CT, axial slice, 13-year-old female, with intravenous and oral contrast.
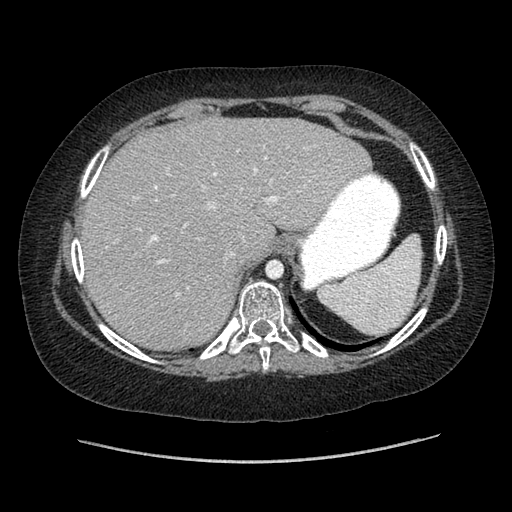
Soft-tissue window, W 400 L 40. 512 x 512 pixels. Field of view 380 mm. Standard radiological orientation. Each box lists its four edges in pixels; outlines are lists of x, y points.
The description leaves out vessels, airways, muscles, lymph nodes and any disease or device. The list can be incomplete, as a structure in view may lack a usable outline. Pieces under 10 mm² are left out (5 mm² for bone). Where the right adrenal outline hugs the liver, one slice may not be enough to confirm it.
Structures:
Vertebral canal: left=253, top=321, right=272, bottom=335
Left lung: outline (316, 335) (319, 335) (326, 340) (336, 344) (355, 348) (348, 350) (333, 347) (324, 344)
Esophagus: left=273, top=233, right=292, bottom=255
Liver: outline (214, 116) (296, 118) (313, 122) (356, 142) (367, 152) (371, 163) (340, 184) (309, 227) (297, 231) (274, 231) (268, 253) (243, 272) (233, 305) (209, 340) (182, 350) (148, 349) (120, 334) (91, 297) (82, 247) (86, 205) (105, 166) (132, 137) (163, 124)
Spleen: outline (411, 234) (420, 237) (421, 278) (413, 305) (394, 327) (380, 334) (363, 333) (320, 301) (317, 294) (320, 286) (379, 264)
Stomach: outline (365, 173) (385, 178) (399, 196) (399, 212) (387, 248) (369, 265) (314, 289) (303, 288) (298, 244) (314, 227) (338, 191) (352, 178)
Bone: left=71, top=240, right=83, bottom=281; outline (105, 146) (110, 146) (112, 149) (103, 161) (98, 176) (90, 190) (84, 196) (82, 196) (82, 180) (86, 173) (86, 170) (97, 151); outline (101, 324) (134, 346) (142, 354) (155, 361) (152, 362) (145, 359) (141, 359) (124, 351) (115, 345) (103, 333) (100, 328); outline (233, 318) (237, 320) (239, 327) (230, 334) (225, 347) (215, 355) (202, 359) (200, 357) (204, 351) (220, 335); outline (258, 282) (269, 284) (279, 291) (283, 308) (282, 321) (297, 342) (298, 349) (296, 351) (289, 350) (278, 341) (269, 342) (264, 338) (272, 330) (272, 327) (266, 320) (257, 320) (251, 329) (260, 337) (258, 342) (249, 342) (235, 353) (230, 350) (230, 344) (234, 336) (242, 329) (242, 317) (239, 312) (240, 295) (248, 286); left=260, top=347, right=270, bottom=368; outline (303, 333) (318, 343) (325, 350) (327, 355) (324, 357) (317, 356) (304, 347); outline (422, 309) (425, 309) (425, 313) (420, 322) (411, 333) (389, 349) (377, 353) (383, 349) (390, 342) (391, 339); outline (410, 141) (414, 142) (419, 147) (429, 164) (434, 180) (432, 188) (427, 185) (416, 165) (414, 155) (409, 146); left=436, top=226, right=446, bottom=262
Body surface (skin): outline (310, 64) (360, 68) (399, 83) (437, 117) (467, 161) (489, 215) (493, 240) (493, 284) (481, 327) (463, 357) (438, 381) (414, 393) (341, 413) (295, 421) (225, 423) (126, 411) (98, 405) (64, 387) (46, 369) (34, 348) (18, 273) (18, 246) (26, 205) (40, 173) (60, 143) (103, 99) (122, 86) (150, 74) (212, 66) (269, 68)